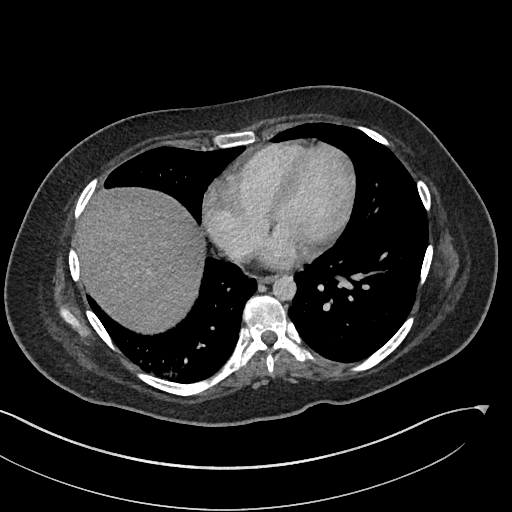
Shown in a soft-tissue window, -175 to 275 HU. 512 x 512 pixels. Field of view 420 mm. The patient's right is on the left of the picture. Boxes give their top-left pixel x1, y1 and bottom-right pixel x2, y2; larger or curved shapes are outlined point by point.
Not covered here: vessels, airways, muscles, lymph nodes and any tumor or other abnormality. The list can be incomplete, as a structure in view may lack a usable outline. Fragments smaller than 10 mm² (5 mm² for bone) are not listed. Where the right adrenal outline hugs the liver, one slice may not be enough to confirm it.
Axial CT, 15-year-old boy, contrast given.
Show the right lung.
Outline [208, 256, 235, 264, 257, 285, 243, 307, 233, 351, 215, 373, 192, 383, 170, 381, 144, 371, 117, 347, 88, 299, 93, 299, 112, 319, 132, 331, 145, 335, 164, 332, 178, 323, 193, 305]; outline [159, 146, 200, 151, 236, 146, 244, 149, 208, 186, 201, 203, 201, 218, 197, 221, 176, 199, 162, 191, 136, 186, 105, 187, 106, 178, 116, 167].
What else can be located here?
- Spinal canal: x1=261 y1=330 x2=276 y2=344
- Left lung: outline [319, 122, 354, 128, 384, 146, 415, 183, 427, 221, 427, 245, 409, 312, 380, 347, 354, 361, 337, 361, 321, 355, 302, 338, 288, 314, 298, 291, 295, 275, 334, 246, 350, 221, 356, 199, 356, 170, 345, 151, 317, 137, 280, 141, 274, 138, 285, 130] with a hole [377, 205, 381, 207, 373, 214, 373, 209] with a hole [385, 251, 388, 252, 388, 255, 378, 262, 378, 258] with a hole [373, 269, 387, 271, 354, 282, 352, 290, 340, 290, 332, 277, 335, 273, 348, 275] with a hole [319, 283, 324, 285, 322, 292, 317, 290] with a hole [363, 283, 368, 283, 370, 288, 363, 290] with a hole [348, 293, 354, 297, 352, 302, 347, 300] with a hole [331, 297, 334, 303, 325, 312, 321, 306]
- Heart: outline [300, 138, 334, 146, 351, 161, 354, 194, 342, 230, 324, 252, 294, 269, 278, 271, 232, 261, 216, 247, 202, 224, 206, 191, 248, 150, 262, 144]
- Esophagus: x1=262 y1=275 x2=274 y2=283
- Liver: outline [126, 187, 153, 190, 171, 197, 188, 212, 203, 236, 202, 271, 195, 299, 180, 320, 156, 333, 140, 333, 115, 320, 88, 291, 80, 273, 76, 228, 87, 203, 101, 190]
- Skeleton: x1=63 y1=311 x2=73 y2=322; x1=69 y1=250 x2=79 y2=280; outline [94, 180, 96, 181, 94, 190, 84, 208, 76, 216, 75, 210, 79, 197, 84, 189]; outline [88, 311, 93, 313, 103, 326, 110, 339, 113, 347, 112, 348, 104, 341, 90, 323, 86, 313]; outline [259, 296, 269, 296, 279, 303, 286, 324, 293, 325, 299, 341, 292, 338, 287, 329, 284, 335, 304, 354, 309, 353, 310, 358, 306, 356, 300, 360, 286, 348, 274, 348, 278, 336, 273, 330, 266, 329, 260, 334, 260, 338, 266, 346, 265, 349, 256, 350, 244, 364, 200, 392, 189, 395, 171, 393, 147, 383, 139, 376, 140, 374, 148, 375, 178, 384, 201, 382, 209, 384, 223, 371, 236, 349, 242, 330, 248, 327, 245, 319, 246, 305, 251, 299]; x1=214 y1=132 x2=253 y2=146; x1=266 y1=355 x2=273 y2=371; outline [410, 318, 412, 319, 412, 323, 407, 333, 394, 349, 374, 365, 366, 369, 355, 369, 380, 349]; outline [360, 128, 366, 128, 379, 134, 386, 140, 387, 143, 382, 143, 374, 139]; x1=418 y1=182 x2=429 y2=208; outline [429, 246, 431, 246, 432, 248, 431, 261, 425, 279, 422, 282, 422, 264, 424, 261, 426, 250]
- Outer skin contour: outline [304, 86, 346, 86, 396, 102, 437, 137, 475, 188, 495, 232, 497, 274, 487, 312, 471, 340, 445, 361, 362, 399, 341, 404, 320, 403, 287, 417, 223, 427, 167, 421, 93, 403, 43, 375, 22, 351, 12, 333, 2, 291, 22, 221, 36, 191, 54, 165, 91, 134, 130, 116, 223, 104]